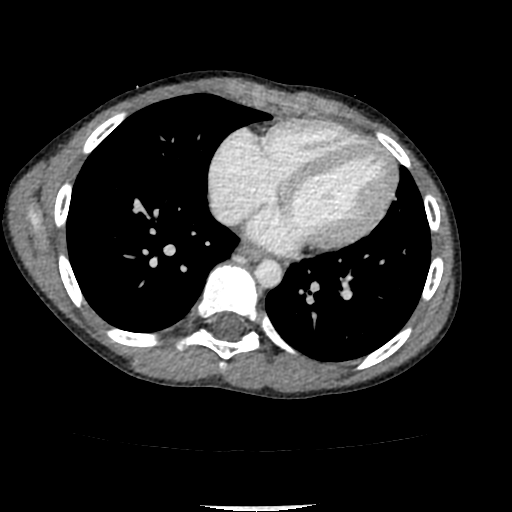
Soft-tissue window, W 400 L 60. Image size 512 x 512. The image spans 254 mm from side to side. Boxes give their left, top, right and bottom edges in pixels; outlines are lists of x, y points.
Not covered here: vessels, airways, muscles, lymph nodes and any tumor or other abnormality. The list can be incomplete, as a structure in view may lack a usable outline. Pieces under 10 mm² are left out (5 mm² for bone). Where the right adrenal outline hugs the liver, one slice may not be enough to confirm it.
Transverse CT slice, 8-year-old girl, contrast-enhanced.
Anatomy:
| Organ or tissue | Where |
|---|---|
| Right lung | outline (191, 94) (210, 94) (268, 115) (266, 119) (252, 121) (230, 131) (215, 148) (207, 164) (207, 210) (237, 242) (227, 257) (211, 266) (197, 298) (180, 319) (154, 331) (130, 331) (109, 323) (88, 302) (74, 274) (66, 234) (72, 191) (88, 157) (127, 118) (153, 104) with a hole (136, 196) (150, 214) (153, 208) (160, 209) (157, 224) (142, 214) (131, 212) (131, 202) with a hole (166, 243) (176, 246) (176, 253) (169, 258) (160, 250) (153, 251) with a hole (122, 253) (135, 253) (140, 257) (127, 260) (121, 256) with a hole (154, 253) (158, 256) (158, 266) (150, 268) (147, 260) |
| Heart | outline (292, 115) (333, 118) (374, 137) (395, 158) (398, 181) (385, 213) (369, 232) (337, 249) (287, 260) (245, 241) (212, 214) (208, 198) (208, 171) (216, 150) (231, 133) (250, 124) |
| Spinal canal | outline (223, 311) (236, 312) (243, 318) (244, 328) (241, 334) (233, 340) (221, 339) (217, 337) (212, 331) (212, 322) (215, 316) |
| Esophagus | left=236, top=244, right=266, bottom=262 |
| Left lung | outline (403, 168) (421, 197) (429, 229) (429, 266) (419, 298) (393, 336) (373, 350) (340, 361) (311, 357) (279, 333) (266, 310) (266, 297) (282, 282) (286, 273) (303, 260) (338, 252) (369, 236) (384, 219) (392, 203) (397, 201) (396, 191) with a hole (352, 265) (354, 295) (346, 302) (337, 295) (338, 278) (346, 274) with a hole (313, 279) (320, 283) (320, 290) (314, 296) (316, 302) (308, 306) (297, 294) (297, 289) (307, 287) with a hole (311, 309) (318, 313) (315, 332) (311, 327) |
| Bones | outline (66, 184) (70, 187) (69, 205) (65, 220) (62, 224) (57, 225) (54, 217) (55, 199) (59, 190); outline (61, 256) (63, 256) (69, 263) (79, 288) (81, 294) (81, 301) (78, 306) (73, 302) (69, 296) (61, 279) (59, 271) (59, 259); outline (122, 113) (124, 115) (119, 123) (90, 151) (85, 152) (84, 145) (91, 133) (105, 121); outline (114, 329) (133, 333) (151, 334) (154, 336) (156, 342) (151, 346) (144, 347) (128, 346) (121, 344) (114, 341) (108, 335) (108, 332); outline (201, 330) (205, 330) (213, 338) (217, 340) (227, 342) (238, 342) (244, 336) (251, 332) (254, 332) (258, 336) (258, 346) (254, 349) (245, 352) (235, 353) (228, 358) (221, 357) (211, 348) (201, 344) (183, 343) (180, 349) (178, 347) (183, 340); outline (225, 265) (235, 266) (245, 270) (253, 280) (256, 293) (254, 319) (251, 319) (248, 314) (242, 315) (226, 309) (216, 311) (207, 316) (200, 313) (198, 307) (204, 298) (206, 285) (211, 274) (217, 268); outline (265, 317) (269, 321) (275, 333) (293, 351) (292, 352) (288, 351) (274, 342) (266, 333) (262, 324); outline (408, 328) (410, 330) (408, 337) (393, 353) (373, 365) (361, 369) (358, 368) (371, 353); outline (378, 133) (384, 134) (399, 145) (409, 159) (409, 166) (406, 166) (401, 163) (392, 154) (386, 146) (378, 139); outline (436, 258) (439, 258) (443, 264) (442, 275) (435, 291) (430, 298) (426, 299) (423, 296) (424, 286) (430, 266); outline (428, 195) (435, 199) (440, 211) (440, 221) (436, 230) (433, 230) (430, 227) (426, 214) (424, 201) (426, 196) |
| Skin surface | outline (207, 70) (244, 72) (351, 96) (389, 119) (425, 157) (443, 186) (453, 211) (459, 239) (461, 282) (457, 307) (446, 332) (414, 365) (370, 387) (298, 399) (153, 383) (120, 370) (85, 345) (53, 314) (24, 278) (1, 238) (1, 211) (12, 183) (24, 165) (56, 136) (112, 98) (164, 78) |